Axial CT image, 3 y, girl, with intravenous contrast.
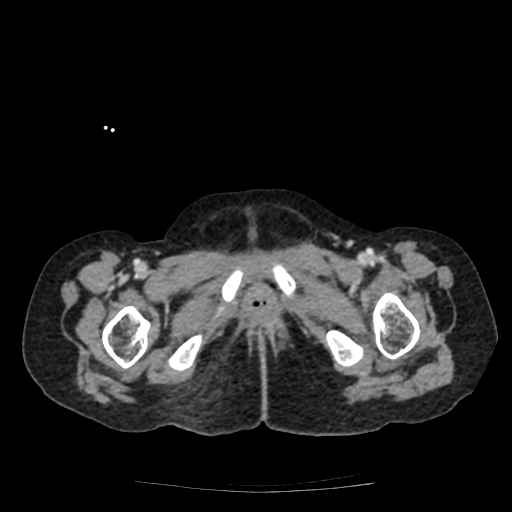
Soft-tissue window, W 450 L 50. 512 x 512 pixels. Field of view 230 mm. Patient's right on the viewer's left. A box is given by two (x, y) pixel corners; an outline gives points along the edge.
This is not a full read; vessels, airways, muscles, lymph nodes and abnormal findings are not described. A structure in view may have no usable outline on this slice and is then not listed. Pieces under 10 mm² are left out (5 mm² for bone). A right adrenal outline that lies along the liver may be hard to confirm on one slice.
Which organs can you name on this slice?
Rectum, right proximal femur and left proximal femur.
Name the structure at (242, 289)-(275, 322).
Rectum.
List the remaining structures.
Right proximal femur: (101, 305)-(151, 368)
Left proximal femur: (372, 292)-(421, 360)
Other bones: outline (196, 335) (201, 336) (201, 342) (191, 365) (183, 370) (177, 370) (171, 367) (169, 364) (169, 359) (180, 346); (222, 270)-(242, 301); (273, 265)-(295, 295); (326, 330)-(363, 366)
Outer skin contour: outline (264, 188) (303, 194) (368, 228) (422, 228) (442, 234) (462, 248) (486, 292) (495, 323) (495, 338) (481, 374) (459, 402) (431, 419) (351, 435) (302, 435) (269, 428) (206, 435) (171, 427) (146, 431) (114, 429) (67, 409) (40, 388) (24, 358) (23, 328) (35, 284) (57, 251) (80, 237) (102, 231) (153, 238) (200, 198)